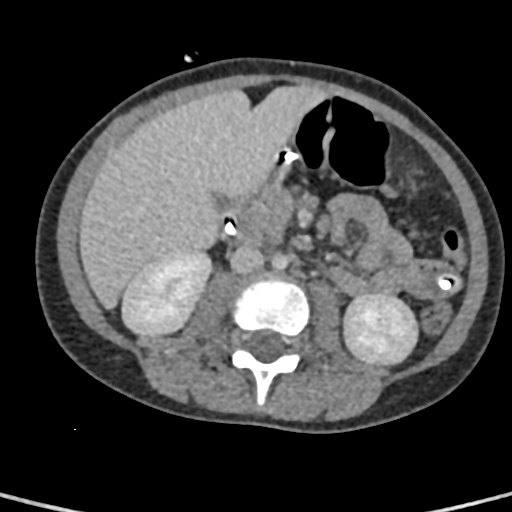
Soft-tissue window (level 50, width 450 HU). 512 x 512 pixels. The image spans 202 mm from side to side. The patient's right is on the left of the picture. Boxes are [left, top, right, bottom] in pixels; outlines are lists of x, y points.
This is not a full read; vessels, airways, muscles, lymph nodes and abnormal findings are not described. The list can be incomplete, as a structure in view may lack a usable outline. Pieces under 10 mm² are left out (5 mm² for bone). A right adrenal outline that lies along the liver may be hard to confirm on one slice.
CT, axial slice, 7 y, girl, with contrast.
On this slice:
- Liver: outline 285,86 307,86 325,95 299,116 287,139 269,156 263,174 250,190 236,196 216,189 211,191 217,218 213,243 206,248 182,248 156,255 132,274 115,304 111,308 105,307 92,290 84,270 80,230 94,179 113,150 142,124 188,102 217,93 239,91 248,98 248,108 252,110 274,90; area 40.0 cm²
- Duodenum: outline 284,147 292,148 296,152 296,160 282,180 243,216 239,235 234,239 226,238 220,224 220,216 225,211 239,204 255,189 264,177 273,154 278,149; area 3.0 cm²
- Small bowel: outline 280,185 290,193 293,200 291,216 283,231 281,242 274,247 235,243 241,235 245,216; outline 342,191 376,199 390,225 409,243 413,257 452,265 462,279 461,288 438,299 419,298 403,290 397,294 372,291 357,296 343,291 318,270 320,261 365,280 372,274 355,261 368,237 365,224 350,217 344,229 347,244 338,246 329,239 333,220 326,203; area 15.3 cm²
- Large bowel: outline 330,95 353,100 387,123 391,141 386,182 399,196 392,198 373,189 350,185 329,169 311,169 301,162 297,150 289,142 292,132 308,109; [420, 301, 452, 337]; [440, 226, 466, 269]; area 13.6 cm²
- Right kidney: outline 188,250 206,255 211,268 186,320 179,328 165,334 145,334 130,329 123,319 121,308 124,292 132,277 143,266 162,255; area 8.6 cm²
- Left kidney: outline 376,293 388,294 404,303 417,325 417,338 412,349 404,358 394,363 377,364 358,358 351,352 344,337 344,317 350,304 361,296; area 6.7 cm²
- Bone: outline 238,350 249,353 257,361 263,364 270,364 285,355 297,355 298,360 296,366 292,371 278,372 273,376 265,393 264,401 263,403 259,404 257,382 254,373 248,367 237,367 232,361 232,356; outline 267,281 293,284 303,293 308,316 306,323 296,334 288,335 270,327 244,329 235,320 235,313 238,308 236,304 244,291 254,284
- Body surface (skin): outline 246,56 327,64 387,84 416,104 459,147 481,177 499,218 510,268 495,326 483,354 450,393 428,407 386,423 341,433 298,433 202,421 155,409 115,391 73,361 52,334 38,295 34,250 44,197 66,155 107,112 141,88 191,66